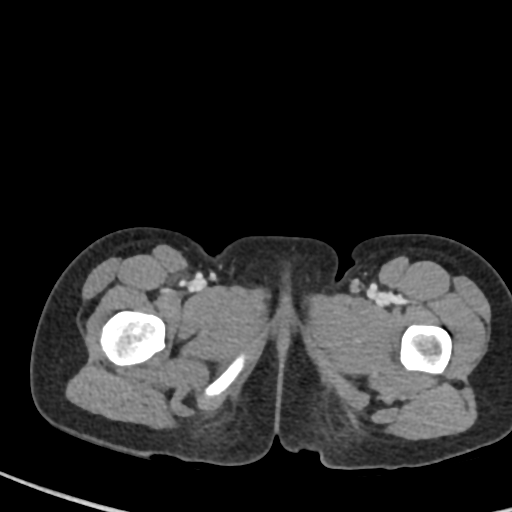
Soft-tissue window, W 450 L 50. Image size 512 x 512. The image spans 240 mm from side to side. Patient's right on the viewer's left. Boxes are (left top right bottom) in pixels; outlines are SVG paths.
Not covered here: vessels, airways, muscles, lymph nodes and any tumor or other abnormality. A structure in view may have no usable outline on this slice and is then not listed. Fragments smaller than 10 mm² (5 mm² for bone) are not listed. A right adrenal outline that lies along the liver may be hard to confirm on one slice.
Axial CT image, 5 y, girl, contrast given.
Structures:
| Structure | Location |
|---|---|
| Right proximal femur | outline M121 311H134L157 316L165 327L163 348L136 363L126 365L114 363L106 355L102 347L101 333L104 324Z |
| Left proximal femur | (400 324 451 373) |
| Other bones | outline M241 356L243 357L242 367L232 381L218 394L208 395L206 393V389L236 359Z |
| Outer skin contour | outline M134 227L171 230L213 249L257 235L312 238L341 254L349 253L369 239L393 234H429L463 244L486 260L510 284V436L425 468L340 470L308 453L287 449H274L249 463L231 466L167 457H139L90 443L57 429L38 410L30 385V357L40 315L58 278L78 254L110 233Z |